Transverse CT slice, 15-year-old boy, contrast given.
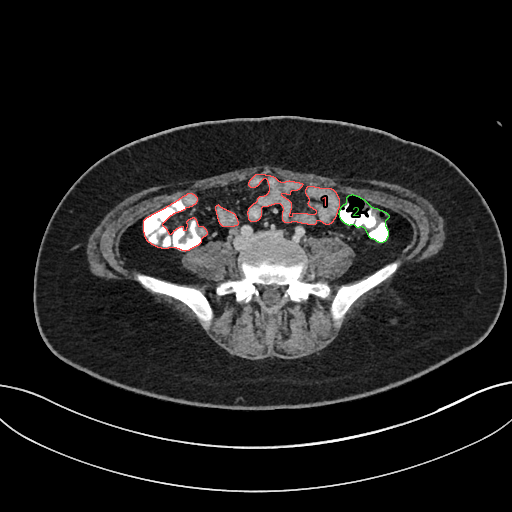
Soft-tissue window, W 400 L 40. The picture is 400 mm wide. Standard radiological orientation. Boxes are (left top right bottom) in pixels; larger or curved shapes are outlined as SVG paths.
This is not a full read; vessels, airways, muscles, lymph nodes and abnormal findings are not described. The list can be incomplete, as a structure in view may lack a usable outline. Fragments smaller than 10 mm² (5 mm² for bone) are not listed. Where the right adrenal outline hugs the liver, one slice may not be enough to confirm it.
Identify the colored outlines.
1: small intestine
2: large intestine
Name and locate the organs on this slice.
- Small intestine: outline M187 193H192L197 197L196 203L174 213L162 224L170 234L180 226H183L185 230L187 226L186 221L194 217L198 225L203 226L207 231V234L201 239V242L185 251L175 247L161 248L148 242L143 232V220Z; outline M218 204L221 207L235 214L238 221L237 225L222 226L219 223L215 210V206Z; outline M255 174L270 175L281 182L289 180L303 184L299 189L292 190L290 194H281L291 202L290 216L292 213L314 214L316 212L307 203L309 200L305 193L307 186L333 189L339 198V207L335 218L329 224L319 220L315 224L296 221L284 222L282 220L283 208L279 203H275L263 206L260 218L256 221H250L247 214L248 208L259 196L265 195L269 190V185L265 178L255 187L248 185L249 180Z
- Large intestine: outline M351 194L359 196L372 207L382 210L389 215L385 221V225L388 230V236L385 241L378 242L370 238L363 227H356L353 224L348 225L340 219L338 214L340 207L346 202V197Z
- Bones: outline M141 276L153 278L168 284L185 288H191L198 291L205 298L209 306L211 312L210 317L208 319H205L183 301L171 295L155 291L145 285L140 280Z; outline M263 263L270 266H283L287 268L300 266L301 270L298 280L305 284L324 285L328 288L327 294L321 296L310 293L305 298L294 300L288 293L289 286L286 283L263 284L260 282H255L253 284L256 293L252 294L247 300L238 299L236 293L230 286L224 293L218 291L223 284L239 282L245 278L242 267L244 264L258 267Z; outline M392 265L395 266L392 272L381 281L359 295L339 317H336L334 315L332 305L341 288L357 284L380 270Z
- Skin surface: outline M268 116L337 120L381 130L434 150L467 177L493 215L507 269L503 304L486 336L464 354L392 389L333 405L271 411H228L164 401L116 387L61 361L47 346L38 329L34 312V273L48 223L72 185L106 155L151 134L198 122Z